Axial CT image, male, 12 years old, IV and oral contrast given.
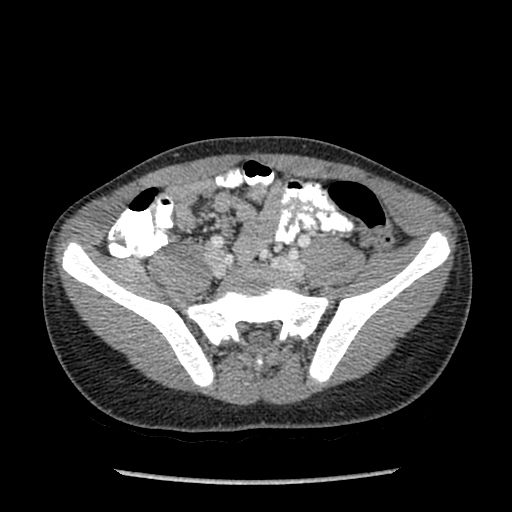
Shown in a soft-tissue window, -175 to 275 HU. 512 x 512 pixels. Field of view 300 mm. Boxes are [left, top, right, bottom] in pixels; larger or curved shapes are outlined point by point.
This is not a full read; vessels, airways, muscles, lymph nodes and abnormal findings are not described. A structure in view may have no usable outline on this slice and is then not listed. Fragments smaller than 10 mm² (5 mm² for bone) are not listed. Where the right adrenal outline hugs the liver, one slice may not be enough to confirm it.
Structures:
Large intestine at outline 152,185 165,187 165,191 157,197 153,205 153,224 158,229 175,236 176,240 147,257 121,258 112,255 108,249 108,230 127,204 142,190; outline 330,177 360,181 368,185 378,195 385,206 393,229 394,238 389,246 370,248 361,242 357,220 341,210 319,183 320,179; about 20.1 cm² on this slice. The small intestine is at outline 245,159 265,164 281,179 314,181 332,205 352,220 353,230 344,235 329,232 313,235 301,231 292,241 276,241 243,264 233,252 242,222 236,219 232,208 218,212 209,197 201,196 190,206 194,216 191,230 168,230 154,221 156,203 168,186 215,176; about 34.7 cm² on this slice. The skeleton is at outline 71,243 77,244 91,261 118,285 138,296 167,305 180,317 209,363 213,376 208,385 199,385 192,379 169,342 151,322 65,270 62,260; outline 273,289 289,290 304,296 324,298 327,301 315,328 306,337 288,334 282,338 282,322 278,319 240,320 235,325 236,338 224,338 215,344 187,311 192,306 215,302 229,292 250,297 260,296; outline 436,232 447,241 449,252 445,259 376,310 357,331 327,379 315,379 310,374 311,364 320,340 341,301 369,292 393,279. Outer skin contour at outline 234,136 296,136 341,146 432,190 445,199 460,217 469,243 472,271 467,320 443,371 426,391 408,405 377,419 336,427 214,433 166,431 129,425 106,415 85,398 63,370 48,336 42,303 46,244 58,218 91,191 156,154 190,142.